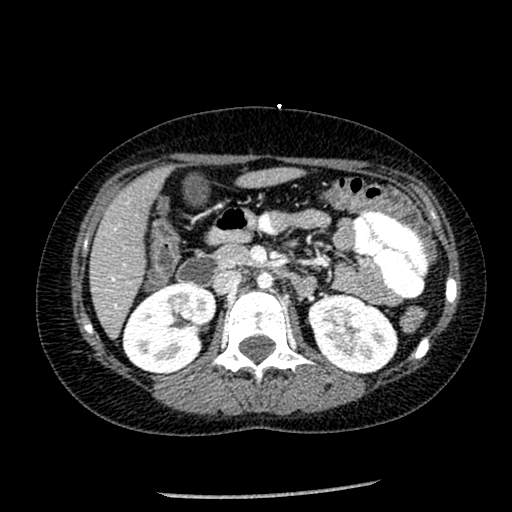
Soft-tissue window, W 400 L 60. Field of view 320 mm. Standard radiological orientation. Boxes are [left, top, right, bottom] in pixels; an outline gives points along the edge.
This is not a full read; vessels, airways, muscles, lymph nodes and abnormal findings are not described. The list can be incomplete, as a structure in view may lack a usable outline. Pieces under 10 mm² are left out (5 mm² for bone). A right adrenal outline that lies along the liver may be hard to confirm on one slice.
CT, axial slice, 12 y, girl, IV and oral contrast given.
Outlined structures:
The spinal canal is at [238, 335, 277, 362]. Liver: outline 166,164 172,168 151,204 145,223 143,275 121,328 112,339 102,327 92,302 89,283 92,245 102,217 117,194 144,173; [235, 167, 305, 187]. The gallbladder is at [181, 171, 210, 208]. The pancreas is at [215, 243, 256, 269]. The duodenum is at [174, 254, 219, 286]; [270, 267, 297, 281]. Small intestine: outline 231,205 246,206 258,214 274,208 293,212 314,207 327,212 332,220 325,228 308,229 294,226 278,235 270,235 258,230 252,241 227,241 215,245 206,245 205,237 208,228 217,216; [283, 237, 301, 248]; [294, 276, 317, 297]; outline 368,211 384,214 412,228 419,236 427,261 427,280 417,296 394,305 377,305 331,286 336,265 332,234 337,221. Large intestine at outline 160,193 166,193 169,196 170,220 182,239 179,247 181,259 173,270 170,282 156,289 145,291 142,288 142,283 149,258 150,226 154,217 156,200; outline 347,175 359,176 368,184 394,186 411,198 433,233 437,247 437,258 433,264 429,263 422,239 413,227 375,209 351,213 331,207 319,198 320,190; [400, 305, 428, 333]. Right kidney: outline 177,283 193,284 208,290 214,297 215,311 205,324 188,326 198,330 201,336 201,348 188,364 170,372 146,371 133,364 124,353 122,335 126,322 144,299. Left kidney: outline 335,294 346,294 373,305 394,328 397,349 382,368 370,373 348,372 330,362 320,351 308,311 321,298. The skeleton is at outline 248,293 269,295 279,302 285,322 288,347 311,363 297,364 293,369 267,366 261,370 261,376 258,378 251,366 242,366 232,371 214,362 228,346 233,306 242,295 with a hole 255,333 267,335 276,344 274,351 258,366 238,349 238,344 245,337; [415, 339, 428, 357]; [446, 279, 456, 301]. Outer skin contour at outline 239,106 310,110 378,130 430,165 467,212 479,238 485,263 487,286 481,325 468,354 453,376 432,398 408,415 381,425 336,433 249,429 188,437 157,435 127,429 96,415 70,393 53,371 37,329 36,282 48,234 74,187 110,151 153,126 188,114.